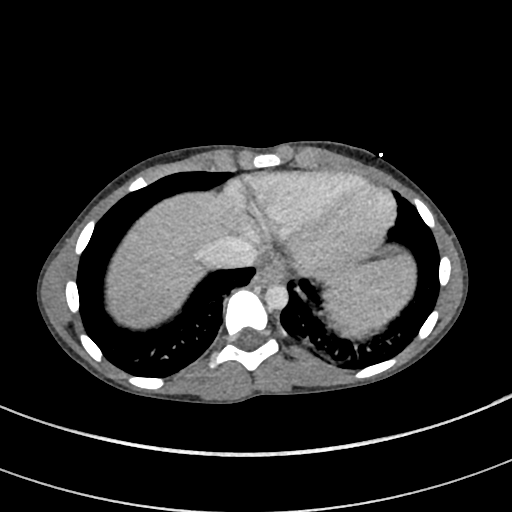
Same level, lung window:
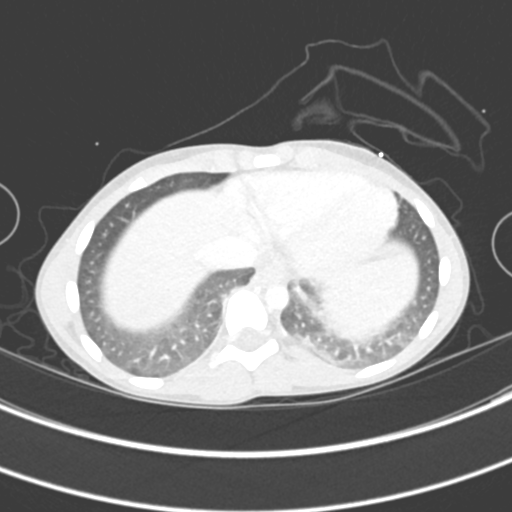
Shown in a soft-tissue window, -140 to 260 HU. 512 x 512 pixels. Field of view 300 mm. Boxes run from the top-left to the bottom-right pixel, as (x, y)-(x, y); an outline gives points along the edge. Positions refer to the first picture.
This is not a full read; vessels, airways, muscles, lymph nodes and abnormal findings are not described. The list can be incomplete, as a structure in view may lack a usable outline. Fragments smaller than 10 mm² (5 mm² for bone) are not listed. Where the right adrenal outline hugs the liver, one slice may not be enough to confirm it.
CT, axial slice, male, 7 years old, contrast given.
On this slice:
- Right lung: outline (180, 172) (224, 172) (228, 175) (207, 189) (180, 191) (160, 199) (129, 225) (111, 252) (101, 279) (104, 313) (117, 328) (132, 333) (155, 333) (167, 329) (178, 318) (195, 289) (210, 274) (243, 268) (251, 269) (253, 274) (244, 285) (236, 285) (221, 295) (221, 317) (215, 336) (196, 358) (161, 377) (134, 375) (111, 362) (86, 331) (80, 313) (77, 283) (80, 258) (97, 223) (117, 202) (131, 192)
- Liver: outline (202, 192) (223, 195) (227, 211) (240, 235) (218, 237) (194, 253) (193, 257) (206, 270) (170, 315) (147, 327) (120, 323) (108, 307) (107, 279) (114, 255) (124, 238) (142, 216) (161, 202) (181, 194)
- Heart: outline (271, 170) (342, 172) (372, 180) (391, 194) (395, 203) (393, 222) (377, 247) (352, 265) (326, 272) (303, 272) (287, 267) (262, 251) (243, 233) (225, 199) (226, 189) (234, 179) (252, 172)
- Spinal canal: outline (245, 328) (252, 328) (256, 330) (261, 337) (259, 345) (254, 349) (243, 349) (237, 343) (237, 336) (239, 332)
- Esophagus: outline (269, 265) (277, 266) (280, 271) (279, 275) (265, 282) (259, 281) (257, 278) (259, 272)
- Left lung: outline (293, 295) (308, 308) (310, 314) (322, 325) (325, 336) (329, 337) (330, 339) (334, 337) (338, 340) (346, 341) (352, 348) (355, 355) (352, 356) (349, 354) (343, 358) (339, 358) (338, 354) (340, 349) (336, 347) (333, 350) (330, 350) (328, 345) (320, 336) (312, 339) (307, 334) (292, 335) (289, 333) (282, 324) (280, 315) (288, 305) (290, 298); outline (396, 194) (417, 211) (433, 236) (439, 256) (437, 268) (439, 289) (433, 308) (417, 332) (408, 342) (401, 345) (398, 352) (382, 361) (363, 364) (359, 350) (362, 348) (370, 352) (371, 345) (375, 341) (380, 344) (384, 342) (391, 344) (392, 339) (386, 337) (386, 332) (408, 306) (415, 302) (419, 276) (418, 262) (408, 246) (391, 237) (391, 231) (398, 217)
- Spleen: outline (401, 254) (410, 256) (415, 264) (415, 284) (407, 301) (391, 318) (375, 327) (362, 331) (340, 327) (326, 307) (325, 289) (328, 279) (344, 270)
- Bones: outline (68, 282) (73, 282) (77, 289) (78, 306) (75, 311) (72, 311) (70, 309) (66, 300) (65, 290); outline (90, 222) (93, 222) (93, 229) (91, 235) (84, 248) (79, 253) (77, 253) (75, 250) (77, 240) (82, 230); (81, 335)-(101, 361); (129, 177)-(146, 190); outline (133, 377) (157, 378) (161, 380) (162, 384) (158, 388) (154, 389) (142, 388) (134, 385) (130, 381) (130, 379); outline (271, 339) (276, 342) (278, 346) (277, 350) (262, 360) (252, 370) (249, 370) (243, 364) (233, 359) (218, 363) (216, 362) (217, 356) (227, 345) (232, 345) (245, 352) (252, 352); outline (241, 290) (246, 290) (257, 296) (265, 311) (267, 321) (265, 326) (260, 330) (250, 326) (244, 326) (234, 334) (230, 335) (226, 326) (228, 302) (235, 293); (254, 154)-(279, 167); outline (389, 360) (395, 361) (391, 366) (383, 371) (366, 377) (356, 376) (359, 372) (369, 366); (414, 199)-(434, 226); (419, 312)-(438, 338); (439, 257)-(450, 284)
- Skin surface: outline (305, 140) (348, 144) (380, 156) (427, 196) (455, 234) (467, 267) (465, 301) (448, 331) (424, 355) (398, 372) (364, 385) (315, 393) (261, 395) (235, 403) (211, 405) (153, 399) (123, 391) (89, 372) (59, 345) (38, 307) (40, 272) (63, 234) (115, 178) (148, 158) (182, 148) (216, 144) (259, 148)